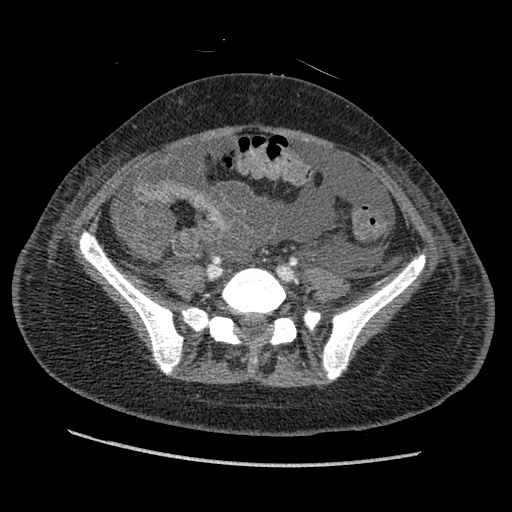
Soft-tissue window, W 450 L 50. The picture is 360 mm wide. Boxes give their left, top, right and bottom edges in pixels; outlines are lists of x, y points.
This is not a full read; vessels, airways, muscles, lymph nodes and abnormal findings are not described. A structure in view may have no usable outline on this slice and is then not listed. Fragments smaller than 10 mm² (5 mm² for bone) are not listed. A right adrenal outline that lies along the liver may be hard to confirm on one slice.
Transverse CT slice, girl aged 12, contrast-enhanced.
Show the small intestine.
Outline (224, 180) (240, 181) (261, 198) (292, 203) (301, 233) (291, 239) (256, 247) (251, 251) (249, 260) (242, 264) (234, 264) (212, 249) (205, 249) (194, 258) (177, 255) (177, 232) (213, 224) (217, 220) (217, 210) (208, 199) (208, 193) (213, 184); 30.2 cm².
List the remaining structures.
- Large intestine: outline (134, 198) (140, 198) (150, 206) (163, 210) (171, 223) (170, 242) (162, 257) (157, 261) (144, 261) (132, 254) (119, 240) (112, 227) (110, 211) (120, 202); outline (253, 133) (285, 137) (297, 149) (301, 158) (309, 167) (307, 178) (300, 183) (262, 179) (248, 174) (236, 173) (227, 167) (224, 158) (230, 153) (236, 141); left=350, top=203, right=394, bottom=244; 36.3 cm²
- Bones: outline (84, 233) (94, 238) (105, 257) (125, 280) (153, 302) (171, 312) (173, 327) (182, 340) (179, 360) (169, 372) (166, 373) (156, 362) (152, 340) (138, 312) (85, 257) (80, 248) (80, 240); outline (190, 308) (197, 308) (199, 310) (202, 310) (205, 313) (208, 322) (216, 316) (229, 318) (233, 322) (232, 331) (238, 341) (236, 343) (229, 343) (216, 340) (210, 333) (208, 323) (199, 330) (195, 330) (185, 321) (184, 315) (182, 313) (183, 310) (186, 311); left=223, top=268, right=285, bottom=313; left=271, top=318, right=296, bottom=344; left=304, top=311, right=319, bottom=329; outline (422, 255) (424, 256) (424, 262) (418, 274) (363, 325) (349, 351) (346, 365) (339, 372) (339, 375) (331, 379) (328, 376) (323, 359) (325, 347) (333, 332) (334, 324) (332, 320) (334, 317) (350, 310) (377, 293)
- Skin surface: outline (242, 72) (306, 80) (347, 99) (376, 121) (421, 164) (455, 210) (489, 279) (495, 317) (489, 348) (479, 371) (463, 388) (434, 408) (372, 429) (330, 431) (301, 437) (199, 431) (140, 419) (86, 399) (53, 379) (26, 345) (12, 305) (14, 267) (64, 177) (97, 144) (162, 94) (200, 78)